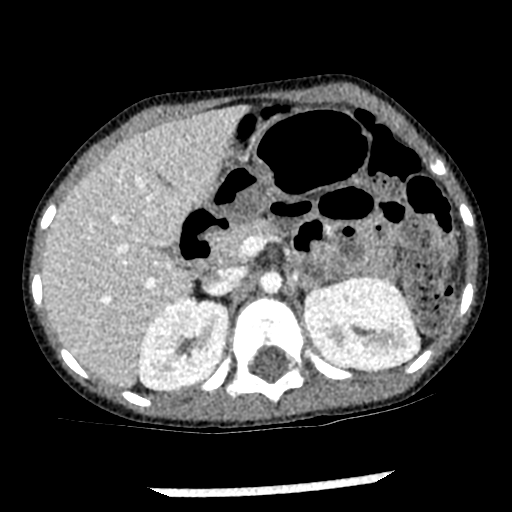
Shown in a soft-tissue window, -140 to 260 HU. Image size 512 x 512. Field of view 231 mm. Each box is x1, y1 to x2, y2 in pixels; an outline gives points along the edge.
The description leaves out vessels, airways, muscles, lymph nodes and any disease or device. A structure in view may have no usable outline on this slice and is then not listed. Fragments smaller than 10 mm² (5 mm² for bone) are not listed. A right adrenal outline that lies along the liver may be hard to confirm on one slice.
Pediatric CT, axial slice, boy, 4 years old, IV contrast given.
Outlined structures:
[{"structure": "spinal canal", "location": ["x1=249 y1=346 x2=292 y2=383"]},
{"structure": "liver", "location": ["outline [239, 105, 250, 107, 231, 130, 217, 177, 207, 197, 183, 216, 177, 237, 169, 249, 176, 264, 190, 278, 192, 289, 161, 308, 145, 328, 137, 352, 136, 382, 129, 387, 110, 384, 75, 358, 59, 337, 46, 310, 43, 259, 52, 222, 72, 188, 111, 149, 128, 137, 169, 121]"]},
{"structure": "stomach", "location": ["outline [319, 105, 335, 106, 353, 115, 369, 140, 365, 165, 343, 183, 300, 197, 281, 197, 270, 189, 252, 162, 251, 153, 256, 140, 270, 122, 291, 112]"]},
{"structure": "pancreas", "location": ["outline [258, 219, 262, 219, 270, 223, 275, 228, 275, 233, 247, 235, 241, 242, 240, 251, 237, 258, 233, 262, 228, 264, 219, 263, 219, 242, 234, 230, 248, 224, 253, 220]"]},
{"structure": "duodenum", "location": ["outline [239, 164, 251, 165, 271, 192, 266, 207, 258, 215, 225, 233, 217, 241, 214, 264, 204, 273, 192, 276, 174, 257, 173, 248, 182, 222, 190, 210, 210, 197, 223, 173]"]},
{"structure": "small intestine", "location": ["outline [346, 184, 358, 184, 374, 196, 394, 199, 405, 206, 406, 213, 397, 235, 396, 281, 372, 273, 306, 287, 297, 281, 290, 251, 267, 215, 269, 203, 273, 199, 296, 200]"]},
{"structure": "large intestine", "location": ["outline [275, 102, 289, 102, 293, 105, 293, 109, 274, 117, 265, 123, 254, 134, 243, 149, 234, 148, 231, 144, 231, 135, 234, 127, 240, 119, 255, 108]", "outline [356, 105, 377, 114, 398, 138, 422, 155, 426, 169, 453, 204, 458, 249, 453, 272, 459, 289, 451, 319, 437, 338, 422, 333, 406, 300, 399, 237, 408, 208, 397, 198, 374, 193, 366, 184, 364, 170, 372, 144, 369, 134, 350, 109]"]},
{"structure": "right kidney", "location": ["outline [186, 296, 224, 306, 228, 324, 223, 351, 214, 370, 206, 378, 176, 389, 150, 389, 139, 378, 142, 340, 154, 319, 169, 304]"]},
{"structure": "left kidney", "location": ["outline [360, 277, 385, 280, 402, 295, 420, 341, 419, 351, 409, 360, 382, 370, 355, 370, 329, 361, 314, 344, 304, 318, 307, 294, 315, 288]"]},
{"structure": "skeleton", "location": ["x1=32 y1=274 x2=42 y2=304", "x1=41 y1=205 x2=56 y2=228", "x1=61 y1=349 x2=87 y2=377", "x1=122 y1=391 x2=150 y2=406", "x1=202 y1=357 x2=230 y2=390", "outline [262, 298, 284, 304, 293, 314, 303, 339, 299, 363, 279, 346, 264, 343, 247, 364, 247, 370, 251, 374, 269, 384, 297, 369, 303, 379, 302, 384, 286, 389, 275, 401, 261, 392, 237, 393, 233, 396, 227, 391, 238, 371, 238, 361, 233, 350, 238, 316, 248, 305]", "x1=306 y1=350 x2=350 y2=379", "x1=406 y1=350 x2=431 y2=372", "x1=431 y1=160 x2=445 y2=174", "x1=460 y1=204 x2=473 y2=225", "x1=460 y1=284 x2=473 y2=313"]},
{"structure": "outer skin contour", "location": ["outline [321, 74, 353, 76, 388, 95, 439, 143, 469, 186, 485, 228, 488, 271, 481, 310, 464, 343, 412, 396, 387, 407, 348, 415, 256, 428, 184, 429, 131, 421, 85, 399, 59, 376, 43, 354, 24, 306, 22, 270, 26, 239, 34, 212, 51, 182, 87, 139, 114, 116, 141, 100, 165, 93, 227, 88]"]}]